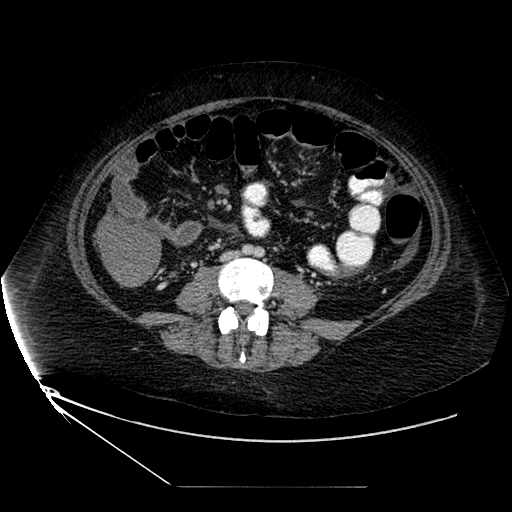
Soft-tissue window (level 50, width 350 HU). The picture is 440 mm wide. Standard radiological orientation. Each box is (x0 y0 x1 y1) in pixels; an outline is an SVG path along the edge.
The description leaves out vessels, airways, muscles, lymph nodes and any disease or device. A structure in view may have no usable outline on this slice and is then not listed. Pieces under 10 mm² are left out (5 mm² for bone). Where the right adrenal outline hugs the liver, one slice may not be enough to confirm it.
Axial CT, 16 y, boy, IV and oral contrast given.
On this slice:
[{"structure": "large intestine", "location": ["outline M111 199L154 232L160 241L157 266L148 280L137 287H124L117 283L105 270L94 245V230Z", "(383 185 423 244)"], "area": "44.7 cm²"},
{"structure": "small intestine", "location": ["outline M268 107L321 112L333 119L340 130H356L373 139L378 145V154L389 164L393 181L379 204L380 228L374 238L373 255L364 270L352 278L334 280L325 277L310 268L305 258L306 251L314 244H323L334 250L338 234L349 227L346 214L355 203L346 183L350 173L342 167L332 145L307 148L287 136L271 140L262 135L261 165L258 171L247 176L238 170L232 158L208 161L202 154L200 140L191 142L183 139L170 152L158 149L136 171L130 186L153 214L177 224L191 220L201 222L200 234L185 246L174 245L112 195L110 184L115 165L133 145L155 131L201 113L233 118L240 113L253 116Z", "(240 179 271 238)"], "area": "130.5 cm²"},
{"structure": "bones", "location": ["(218 306 238 334)", "outline M236 256L265 264L270 268L273 275V285L269 295L262 300L263 304L261 307L268 313L267 330L262 336L257 335L247 327V319L258 305L244 299L231 301L219 289V281L223 272L221 268L234 260Z", "(239 352 245 363)"]},
{"structure": "skin surface", "location": ["outline M257 60L313 64L362 80L403 107L437 144L473 207L507 285L503 319L485 365L443 389L424 393L398 407L311 420L219 415L175 401L132 393L73 373L38 380L14 337L1 297L0 278L65 166L116 109L146 88L187 70Z"]}]